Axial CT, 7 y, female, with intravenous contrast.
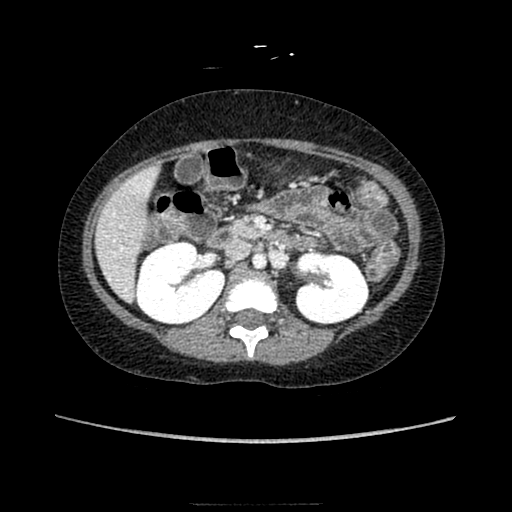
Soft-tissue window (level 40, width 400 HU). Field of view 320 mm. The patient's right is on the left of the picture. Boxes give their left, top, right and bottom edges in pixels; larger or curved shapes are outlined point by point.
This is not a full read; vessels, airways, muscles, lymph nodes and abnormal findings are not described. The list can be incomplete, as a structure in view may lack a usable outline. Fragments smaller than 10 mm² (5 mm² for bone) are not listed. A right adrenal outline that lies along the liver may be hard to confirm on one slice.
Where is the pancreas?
At left=233, top=219, right=260, bottom=238.
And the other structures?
- Spinal canal: left=235, top=310, right=263, bottom=328
- Liver: outline (154, 164) (159, 166) (145, 201) (145, 232) (135, 259) (133, 300) (127, 302) (113, 290) (100, 267) (95, 247) (96, 227) (113, 194) (137, 172)
- Gallbladder: left=174, top=154, right=203, bottom=183
- Duodenum: left=207, top=226, right=232, bottom=247; left=271, top=234, right=300, bottom=246
- Small intestine: outline (312, 185) (339, 186) (361, 209) (386, 210) (396, 220) (399, 227) (397, 232) (363, 251) (345, 252) (335, 249) (316, 228) (247, 207) (281, 192); left=299, top=236, right=318, bottom=248
- Large intestine: outline (180, 189) (195, 190) (206, 199) (215, 215) (215, 226) (200, 242) (180, 236) (174, 241) (160, 242) (153, 248) (146, 249) (150, 201) (155, 195) (162, 192); left=204, top=145, right=247, bottom=192; left=355, top=180, right=388, bottom=209; left=365, top=240, right=399, bottom=283
- Right kidney: outline (174, 243) (188, 243) (195, 248) (196, 257) (191, 274) (216, 270) (224, 278) (223, 285) (210, 306) (197, 317) (180, 323) (169, 323) (148, 315) (137, 300) (137, 285) (145, 258) (154, 250)
- Left kidney: outline (307, 253) (341, 255) (353, 261) (362, 274) (368, 290) (365, 304) (356, 314) (341, 321) (322, 323) (310, 320) (300, 312) (296, 305) (296, 293) (299, 287) (304, 284) (317, 286) (319, 281) (317, 275) (303, 272) (298, 267) (300, 257)
- Bones: left=226, top=280, right=276, bottom=312; outline (237, 325) (240, 325) (247, 330) (254, 330) (258, 327) (263, 326) (267, 332) (267, 336) (260, 339) (256, 343) (253, 349) (253, 354) (251, 356) (248, 355) (246, 345) (243, 340) (241, 338) (232, 336) (229, 332) (233, 327)
- Skin surface: outline (230, 88) (292, 92) (356, 114) (379, 130) (407, 158) (429, 188) (439, 210) (445, 241) (437, 297) (415, 338) (398, 356) (373, 373) (347, 383) (303, 389) (281, 389) (252, 381) (194, 385) (149, 379) (123, 371) (103, 360) (72, 324) (60, 292) (58, 243) (66, 208) (82, 179) (125, 131) (152, 111) (192, 94)